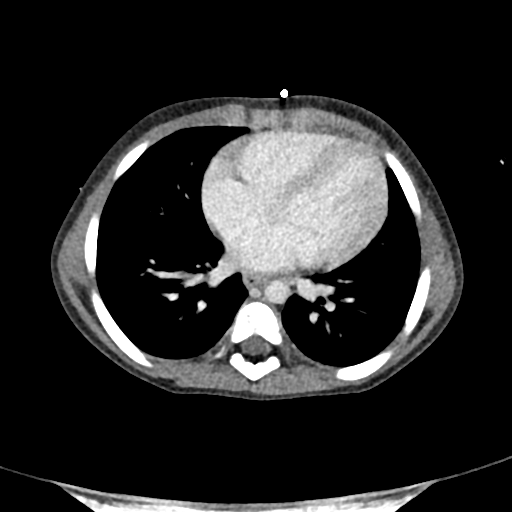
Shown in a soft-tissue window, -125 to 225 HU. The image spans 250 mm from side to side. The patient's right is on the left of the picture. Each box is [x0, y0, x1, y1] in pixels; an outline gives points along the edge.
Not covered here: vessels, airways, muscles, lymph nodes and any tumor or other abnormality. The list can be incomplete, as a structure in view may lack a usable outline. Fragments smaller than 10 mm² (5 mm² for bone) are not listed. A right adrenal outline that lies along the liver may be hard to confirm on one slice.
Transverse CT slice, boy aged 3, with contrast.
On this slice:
- Right lung: outline 205,125 242,126 247,129 211,159 202,180 201,206 209,228 224,249 210,277 216,282 239,273 248,294 231,325 210,349 193,358 166,359 136,346 104,304 96,283 98,227 112,186 151,145 176,130
- Heart: outline 260,131 340,136 362,142 374,150 385,179 386,213 374,235 358,252 327,271 276,274 242,266 223,246 204,214 204,176 224,146
- Vertebral canal: [242, 336, 266, 354]
- Esophagus: [244, 273, 262, 287]
- Left lung: outline 389,171 403,193 419,244 415,288 403,322 388,343 356,363 343,365 332,363 327,356 317,353 313,357 308,355 286,330 282,321 284,309 293,296 301,298 311,305 305,313 313,326 321,319 328,338 333,327 339,338 343,336 338,325 327,315 335,312 339,305 353,304 357,300 353,295 340,292 343,285 353,284 355,280 335,274 357,264 382,231 390,213
- Bone: [84, 218, 97, 269]; outline 94,296 97,296 99,298 115,324 143,355 147,362 146,364 140,363 130,357 112,339 98,317 93,302; [117, 144, 145, 174]; outline 235,354 239,354 245,361 253,364 264,362 269,358 273,357 278,361 278,365 274,369 262,376 256,379 251,379 244,375 231,363 231,359; [232, 302, 280, 343]; outline 385,353 388,354 386,360 377,369 364,377 357,379 343,379 338,375 339,371 343,368 360,364; outline 388,155 393,156 398,161 409,177 419,203 419,209 417,211 415,211 411,207 394,171 388,163; outline 425,271 429,273 429,286 427,296 417,321 413,327 408,330 406,328 408,312 414,298 420,277
- Body surface (skin): outline 296,95 327,96 360,106 384,120 411,149 441,199 461,255 463,283 451,318 433,342 412,361 374,387 355,393 271,401 194,395 162,389 123,369 78,330 62,306 52,279 50,260 54,241 86,179 125,132 160,108 212,96 276,99